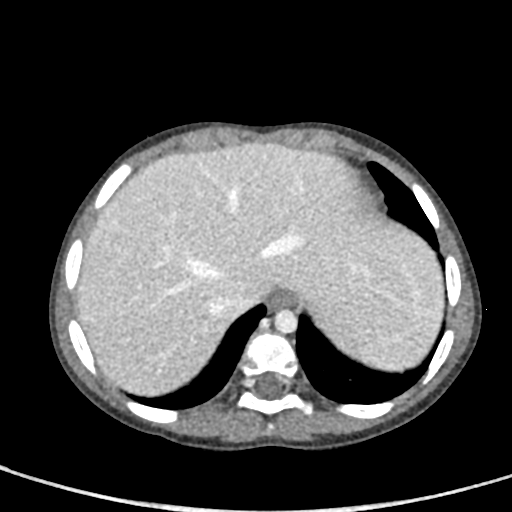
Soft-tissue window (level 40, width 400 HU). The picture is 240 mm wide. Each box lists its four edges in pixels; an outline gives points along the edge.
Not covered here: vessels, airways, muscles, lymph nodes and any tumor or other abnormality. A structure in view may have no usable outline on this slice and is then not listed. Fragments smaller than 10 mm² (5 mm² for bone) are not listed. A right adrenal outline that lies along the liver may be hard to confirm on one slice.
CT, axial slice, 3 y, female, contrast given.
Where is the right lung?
Outline (260, 305) (265, 308) (265, 313) (247, 339) (228, 380) (215, 395) (202, 403) (185, 408) (156, 407) (138, 399) (165, 396) (190, 383) (209, 363) (231, 325) (248, 311).
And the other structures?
Liver: outline (235, 145) (298, 148) (334, 156) (358, 167) (375, 208) (432, 247) (441, 281) (422, 289) (377, 298) (301, 300) (286, 287) (272, 290) (262, 300) (231, 296) (224, 305) (223, 333) (201, 367) (187, 381) (160, 394) (132, 393) (113, 383) (99, 368) (78, 311) (80, 275) (92, 230) (117, 192) (150, 163) (172, 154) (209, 153)
Spinal canal: left=255, top=373, right=286, bottom=399
Esophagus: left=270, top=289, right=296, bottom=310
Left lung: outline (302, 316) (309, 320) (337, 352) (369, 370) (388, 375) (403, 375) (422, 366) (424, 369) (409, 387) (383, 401) (344, 403) (332, 399) (312, 384) (298, 357) (296, 334); outline (370, 163) (375, 163) (383, 167) (411, 192) (433, 229) (437, 241) (435, 248) (417, 231) (390, 214) (386, 196) (369, 169)
Spleen: outline (436, 284) (443, 288) (443, 309) (436, 335) (425, 354) (400, 371) (377, 367) (343, 351) (305, 304) (306, 301) (386, 299) (420, 292)
Heart: left=372, top=190, right=383, bottom=204
Skeleton: left=65, top=240, right=82, bottom=288; outline (72, 321) (78, 324) (86, 339) (93, 359) (93, 367) (95, 371) (94, 373) (84, 365) (73, 346) (69, 334) (69, 325); outline (123, 165) (126, 165) (130, 168) (129, 173) (114, 190) (104, 204) (99, 207) (96, 207) (96, 199) (102, 187) (109, 177); outline (130, 402) (152, 408) (175, 412) (176, 418) (171, 422) (156, 422) (146, 419) (136, 414) (130, 409) (128, 406) (128, 403); outline (246, 392) (250, 393) (258, 399) (267, 401) (280, 400) (287, 395) (294, 394) (306, 406) (310, 407) (311, 412) (307, 413) (302, 408) (294, 406) (285, 407) (276, 412) (266, 413) (243, 405) (241, 406) (238, 403) (240, 398); left=244, top=333, right=296, bottom=376; left=340, top=403, right=392, bottom=418; left=413, top=184, right=438, bottom=227; outline (447, 331) (451, 331) (453, 335) (453, 340) (448, 354) (437, 371) (424, 383) (424, 380) (429, 372) (430, 363) (438, 345); left=446, top=256, right=460, bottom=305
Outer skin contour: outline (194, 122) (245, 125) (325, 122) (345, 126) (392, 148) (433, 189) (453, 219) (469, 255) (479, 288) (481, 323) (477, 340) (463, 368) (424, 411) (378, 437) (347, 447) (321, 451) (282, 447) (204, 451) (177, 445) (115, 419) (97, 407) (72, 382) (54, 348) (48, 319) (54, 267) (70, 221) (96, 181) (121, 154) (153, 134)